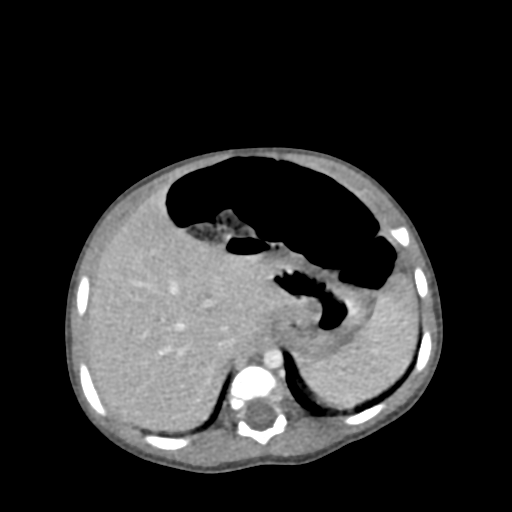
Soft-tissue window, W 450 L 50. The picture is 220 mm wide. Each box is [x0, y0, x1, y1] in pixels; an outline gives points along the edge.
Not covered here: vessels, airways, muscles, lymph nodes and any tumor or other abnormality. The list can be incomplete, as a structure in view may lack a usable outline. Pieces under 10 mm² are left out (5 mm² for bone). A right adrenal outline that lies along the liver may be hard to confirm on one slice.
CT, axial slice, girl, younger than 2 years, with contrast.
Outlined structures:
[{"structure": "liver", "location": ["outline 160,190 163,215 177,232 214,252 255,266 259,278 287,300 271,312 265,332 233,359 206,418 178,431 141,429 115,414 96,387 88,351 90,301 102,252 117,228"]},
{"structure": "large intestine", "location": ["outline 239,154 275,156 313,166 346,184 366,202 386,228 400,255 398,268 380,287 373,303 365,295 304,263 279,243 270,243 255,235 234,235 226,240 223,249 218,250 186,235 170,222 164,211 163,197 174,179 204,164"]},
{"structure": "small intestine", "location": ["outline 242,236 255,236 270,244 278,244 282,246 287,251 287,253 284,256 267,259 260,266 226,255 224,253 224,250 228,239 231,237"]},
{"structure": "spinal canal", "location": ["outline 255,400 264,400 268,402 271,405 274,412 273,422 268,427 263,429 256,429 250,426 245,418 245,411 247,406"]},
{"structure": "stomach", "location": ["outline 276,258 299,262 369,302 369,314 359,329 337,348 311,363 303,363 296,351 272,329 273,313 290,301 260,274 262,266"]},
{"structure": "left lung", "location": ["[289, 378, 306, 404]"]},
{"structure": "spleen", "location": ["outline 397,272 410,279 417,300 417,338 409,363 391,384 354,405 338,407 323,401 308,385 302,371 345,345 364,327 374,311 378,293"]},
{"structure": "bones", "location": ["[77, 277, 88, 314]", "[80, 365, 104, 414]", "[146, 436, 187, 449]", "outline 249,366 257,366 267,370 274,378 275,385 267,395 255,396 247,399 244,401 241,407 235,409 232,407 231,403 233,397 231,394 232,383 235,377 244,368", "outline 280,414 283,415 286,421 283,430 280,433 271,436 265,443 260,443 252,437 241,435 238,432 238,424 241,421 244,422 250,429 262,432 271,428", "[346, 405, 383, 424]", "[391, 227, 409, 245]", "[415, 268, 427, 296]", "[417, 332, 431, 370]"]},
{"structure": "skin surface", "location": ["outline 257,148 311,152 350,164 372,178 401,207 419,236 435,276 443,322 439,358 427,386 402,415 317,459 219,473 188,471 154,463 111,441 88,418 78,402 68,373 64,343 66,300 72,273 98,219 133,184 191,158 227,150"]}]